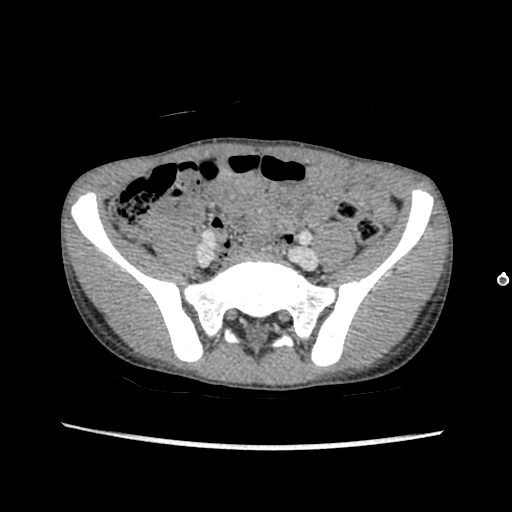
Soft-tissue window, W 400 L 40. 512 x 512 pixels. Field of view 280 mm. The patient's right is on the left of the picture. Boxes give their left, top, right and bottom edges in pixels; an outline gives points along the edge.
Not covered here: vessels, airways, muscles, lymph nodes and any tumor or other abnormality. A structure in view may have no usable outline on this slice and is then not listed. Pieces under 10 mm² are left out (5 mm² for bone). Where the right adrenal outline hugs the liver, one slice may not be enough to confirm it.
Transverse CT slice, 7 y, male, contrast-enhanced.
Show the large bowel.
Outline (341, 199) (351, 200) (358, 204) (364, 210) (373, 214) (383, 226) (383, 233) (372, 242) (361, 245) (357, 241) (351, 226) (347, 222) (340, 220) (334, 213) (334, 206).
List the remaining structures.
Small bowel: outline (238, 153) (281, 156) (372, 178) (388, 193) (396, 209) (395, 218) (386, 223) (357, 201) (339, 197) (332, 205) (331, 215) (319, 224) (300, 229) (288, 250) (249, 249) (221, 262) (214, 259) (217, 232) (213, 228) (186, 228) (142, 241) (126, 235) (114, 219) (113, 196) (142, 172) (168, 162)
Bone: outline (88, 193) (95, 195) (103, 230) (119, 254) (144, 275) (171, 282) (179, 290) (181, 308) (192, 322) (202, 349) (201, 355) (195, 361) (182, 360) (176, 355) (157, 302) (147, 288) (82, 233) (71, 213) (71, 208) (80, 197); outline (247, 261) (283, 265) (310, 284) (333, 290) (333, 301) (318, 313) (308, 336) (296, 333) (294, 318) (286, 309) (255, 316) (237, 307) (228, 308) (223, 313) (221, 324) (214, 334) (206, 332) (197, 310) (186, 298) (185, 289) (209, 282) (228, 268); left=225, top=332, right=235, bottom=342; left=274, top=336, right=292, bottom=346; outline (414, 190) (425, 192) (433, 199) (423, 233) (411, 248) (381, 275) (364, 296) (348, 326) (338, 359) (326, 366) (317, 365) (312, 360) (312, 349) (323, 323) (334, 310) (340, 286) (365, 278) (391, 255) (405, 231)
Body surface (skin): outline (222, 137) (315, 144) (398, 164) (425, 175) (434, 183) (443, 198) (451, 225) (451, 276) (435, 327) (406, 363) (391, 373) (359, 383) (290, 391) (257, 391) (207, 384) (133, 365) (111, 352) (93, 335) (74, 304) (62, 262) (60, 219) (71, 186) (84, 173) (102, 164) (160, 154) (199, 140)